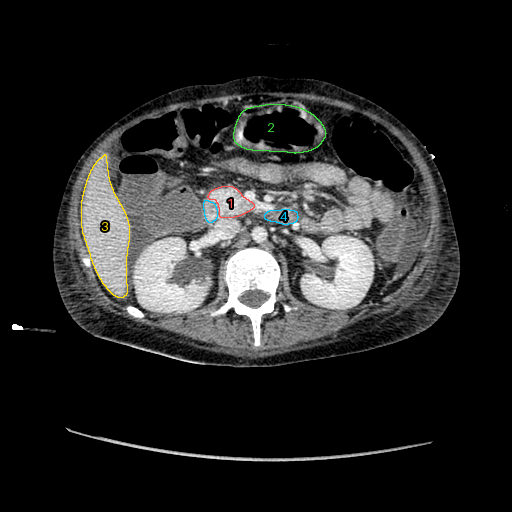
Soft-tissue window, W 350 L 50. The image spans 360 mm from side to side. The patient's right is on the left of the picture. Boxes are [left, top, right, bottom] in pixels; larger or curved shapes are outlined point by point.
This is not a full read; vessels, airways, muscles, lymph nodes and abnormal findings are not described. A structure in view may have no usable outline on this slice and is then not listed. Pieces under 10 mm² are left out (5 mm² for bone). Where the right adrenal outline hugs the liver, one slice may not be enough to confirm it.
CT, axial slice, male aged 12.
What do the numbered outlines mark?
1: pancreas
2: stomach
3: liver
4: duodenum
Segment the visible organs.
Vertebral canal: [241, 290, 265, 307]. Liver: outline 104,154 111,186 129,224 126,256 127,293 123,297 113,295 99,278 81,227 81,200 86,180 93,165. Stomach: outline 265,104 291,105 310,112 323,125 325,137 317,147 295,153 241,147 233,138 238,116 246,108. Pancreas: [207, 186, 254, 217]. The duodenum is at [203, 200, 217, 222]; [264, 209, 298, 224]. Small bowel: outline 235,156 260,163 333,164 350,178 359,176 375,187 387,190 393,200 391,215 386,222 373,219 367,228 327,234 306,233 300,227 301,217 305,215 318,221 330,207 344,209 348,204 344,193 335,186 324,186 310,180 268,183 231,172 217,164. The large bowel is at outline 201,103 220,105 235,116 233,125 222,135 220,149 210,154 191,144 180,157 155,157 162,170 181,178 194,192 205,226 195,231 154,238 137,217 126,211 116,193 120,180 115,164 116,140 123,130 140,120; outline 347,114 360,114 376,123 415,170 415,178 405,193 409,222 395,263 383,260 376,251 376,240 394,213 394,196 381,185 348,170 332,150 332,126 340,116. Right kidney at outline 169,237 182,238 186,242 188,253 171,270 171,282 182,284 193,278 200,280 207,278 211,285 207,296 199,306 186,313 173,315 158,314 143,308 136,298 133,279 134,264 142,250 155,241. Left kidney at outline 336,235 353,236 364,241 372,251 375,262 371,284 362,300 356,306 345,310 332,310 310,303 300,287 300,278 304,273 313,273 325,279 334,277 335,265 321,258 321,246 325,238. The bone is at [84, 259, 89, 265]; [127, 307, 142, 317]; outline 249,248 266,251 279,268 273,309 260,317 258,345 254,344 252,321 248,316 238,314 233,306 223,313 212,314 228,301 229,290 225,279 227,262 239,251 with a hole 252,287 257,287 272,295 255,309 244,305 237,299 244,290. Body surface (skin) at outline 250,76 310,78 339,86 389,112 430,153 449,202 459,250 459,276 450,302 429,327 400,341 366,351 267,367 231,367 181,361 102,339 83,329 72,318 58,291 52,250 64,189 82,154 106,129 162,94 186,86 219,84.